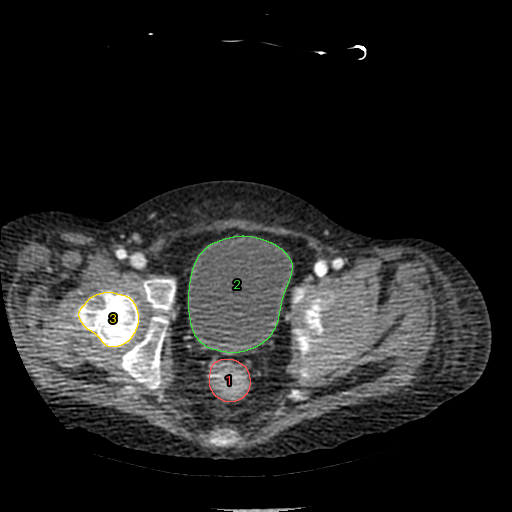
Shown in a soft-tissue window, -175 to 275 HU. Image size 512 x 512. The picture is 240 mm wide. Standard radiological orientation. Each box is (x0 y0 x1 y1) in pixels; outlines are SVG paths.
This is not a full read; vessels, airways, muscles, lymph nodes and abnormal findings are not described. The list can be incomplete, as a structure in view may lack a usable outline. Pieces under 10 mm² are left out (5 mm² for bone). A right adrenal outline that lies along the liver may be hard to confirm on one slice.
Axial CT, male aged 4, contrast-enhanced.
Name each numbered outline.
1: rectum
2: urinary bladder
3: right femoral head
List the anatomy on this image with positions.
The right femoral head is at outline M103 292L125 295L133 301L137 309L138 324L135 332L128 341L118 346L105 345L93 332L82 324L78 316L80 308L90 297Z. Urinary bladder at outline M242 235L263 239L281 248L291 260L292 270L278 320L270 336L253 348L226 352L205 346L194 335L188 311L189 282L198 255L208 245Z. The rectum is at outline M220 359H233L246 367L249 373L250 385L247 393L242 398L235 401H224L215 396L210 389V368L214 362Z. Other bones: outline M157 317L165 318L167 321L165 325V335L161 341L159 351V365L156 368L161 375L162 382L160 387L150 389L143 381L138 380L122 366V359L125 354L146 338L150 322Z; outline M150 280H170L173 282V297L167 309L154 307L148 299L144 283Z; (210 435 229 445); (298 336 307 351); (308 306 321 329). The outer skin contour is at outline M220 180L272 186L301 198L356 232L382 238L426 240L452 254L475 281L489 316V355L478 378L467 389L416 420L327 449L283 457L202 459L159 455L117 445L64 422L33 381L1 302V226L41 211L113 218L164 192Z.